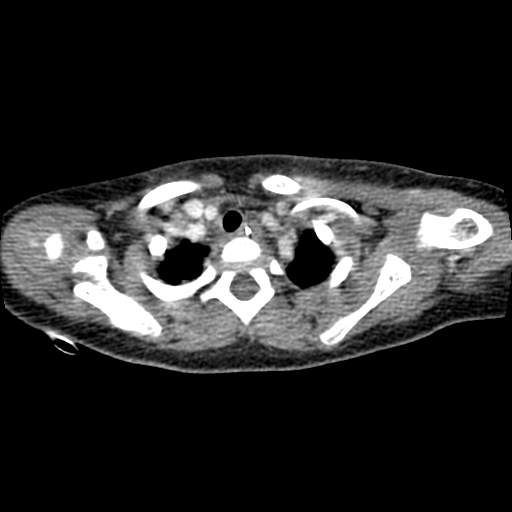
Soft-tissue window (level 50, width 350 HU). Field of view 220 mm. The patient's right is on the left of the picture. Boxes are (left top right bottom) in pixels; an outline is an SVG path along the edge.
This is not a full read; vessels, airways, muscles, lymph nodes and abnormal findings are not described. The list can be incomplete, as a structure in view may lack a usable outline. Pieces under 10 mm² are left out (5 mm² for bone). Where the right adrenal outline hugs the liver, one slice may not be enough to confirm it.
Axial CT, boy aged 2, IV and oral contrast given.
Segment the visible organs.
The spinal canal is at outline M238 274H248L257 283V289L255 293L248 299L238 298L231 292L232 280Z. Right lung at outline M188 243L200 246L206 250L200 258L199 270L192 277H182L175 282H171L163 278L161 275L160 268L167 257L181 250Z. The left lung is at outline M307 231L313 233L321 245L331 255V261L326 275L315 283L295 281L288 274V268L296 257L300 240Z. The esophagus is at (239 221 257 237). The bones are at (44 234 62 259); outline M89 256H103L105 258V278L109 284L116 291L131 298L151 315L161 328L158 335L119 327L112 323L109 316L102 310L74 293V288L79 283L90 282L95 285L99 281L87 272L73 270L80 260Z; (87 230 103 249); outline M180 181L191 182L196 184L197 187L191 191L177 195L160 203L149 207L140 208V203L147 193L161 185Z; outline M208 266H211L215 270V274L210 281L201 285L186 297L172 300L170 302H167L159 298L153 293L140 275L141 273H144L147 276L163 284L170 286H181L196 280L207 269Z; (149 235 166 255); outline M254 268H261L265 272L269 279L270 287L274 292L273 295L247 323H245L232 309L218 298L210 297L205 300L202 299L201 296L216 284L225 271L234 272L229 285L230 293L238 300L246 301L251 299L261 289L250 273V271Z; outline M236 238H247L255 242L259 247V254L254 259H251L247 262L224 261L222 257L224 246Z; (263 175 300 194); (270 260 282 273); (313 219 333 243); outline M388 254L398 257L409 266L410 279L369 309L341 339L333 343H325L320 336L340 319L358 310L371 297Z; (330 257 352 286); outline M459 208L469 209L483 217L491 226V234L480 243L467 248H445L433 245L423 246L420 239L421 236L418 232L421 228V221L424 214L428 213L435 216L448 217Z. Skin surface: outline M266 153L376 160L462 176L491 185L510 207V302L493 317L460 323L396 347L317 367L287 371L186 373L139 365L63 343L22 322L1 301V216L19 202L49 190L181 160Z.